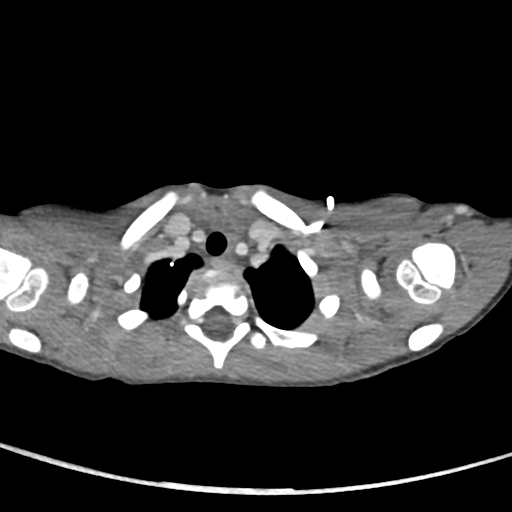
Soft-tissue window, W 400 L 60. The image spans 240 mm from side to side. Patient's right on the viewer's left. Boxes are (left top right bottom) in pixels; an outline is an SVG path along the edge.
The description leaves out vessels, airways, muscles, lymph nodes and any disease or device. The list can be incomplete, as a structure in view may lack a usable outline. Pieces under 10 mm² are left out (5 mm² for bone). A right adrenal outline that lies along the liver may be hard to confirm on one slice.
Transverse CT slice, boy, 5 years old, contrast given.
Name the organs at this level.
Right lung, spinal canal, esophagus and left lung.
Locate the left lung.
Outline M277 249H281L297 261L307 278L311 291V308L298 323L291 327L273 325L262 316L254 298L252 286L246 276L248 270H258L269 262Z; 7.6 cm².
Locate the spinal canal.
At (203 307 233 338).
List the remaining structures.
- Right lung: outline M190 256L197 257L200 263L192 267L187 273L181 288L175 296L174 309L169 313L160 315H155L145 309L142 306V298L152 268L164 260L172 268L178 261Z; 4.2 cm²
- Esophagus: (210 258 233 271)
- Bones: (0 248 47 311); (9 329 40 351); (68 273 87 303); (118 309 146 330); outline M171 192L176 196V200L163 217L156 222L138 240L127 248H124L122 246V239L128 228L150 206Z; (124 274 140 292); (178 290 186 303); outline M241 323H246L249 326V330L228 350L223 360L222 366L220 368H217L214 365V359L210 351L201 342L189 335L184 328L190 324L196 325L201 330L203 335L208 339L214 342L224 343L234 335L236 327Z; outline M221 284H229L237 287L233 296L235 298L244 296L247 302V307L245 311L240 315H234L222 305L215 304L199 317L201 319L200 321L197 318H192L188 312L191 302L195 298L204 299L206 297L207 290L211 286L215 287Z; (251 333 265 348); outline M259 191L264 192L289 208L304 224L302 226L292 229L267 216L252 202L253 196Z; outline M257 318L279 330L309 333L315 335L316 338L312 343L306 347L290 348L282 345H275L266 333L256 323Z; (298 250 317 276); (319 295 339 318); (362 269 380 298); outline M428 243H439L449 247L454 256L455 270L453 282L448 288L438 285L437 287L440 290L439 296L431 303H420L414 300L399 283L396 274L400 264L407 260L415 267L421 279L426 282L427 280L413 260L412 252L416 248Z; (409 324 442 350)
- Skin surface: outline M182 183L211 186L258 184L308 197L355 198L400 193L429 201L460 202L491 214L510 215V294L471 328L432 353L373 377L331 386L136 385L84 379L1 352V212L47 203L109 207L162 186Z